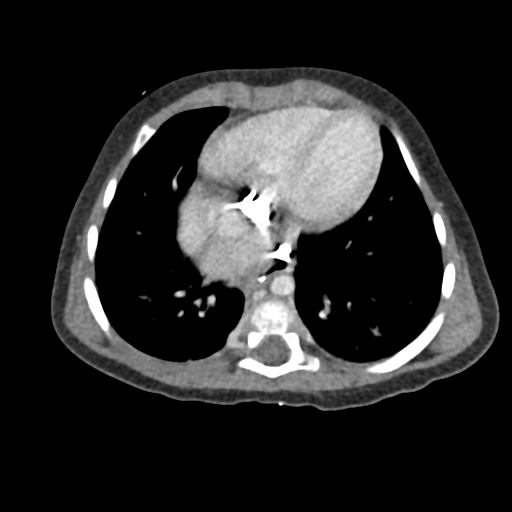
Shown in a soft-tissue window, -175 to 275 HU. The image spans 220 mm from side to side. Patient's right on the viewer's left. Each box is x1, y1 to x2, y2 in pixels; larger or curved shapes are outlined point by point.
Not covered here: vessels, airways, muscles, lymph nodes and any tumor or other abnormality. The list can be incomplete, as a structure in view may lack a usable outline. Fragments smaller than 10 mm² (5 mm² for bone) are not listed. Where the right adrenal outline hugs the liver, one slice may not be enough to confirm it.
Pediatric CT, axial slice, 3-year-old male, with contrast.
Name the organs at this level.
Spinal canal, right lung, left lung, heart, esophagus and liver.
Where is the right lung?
Outline [203, 108, 223, 108, 226, 113, 204, 138, 195, 158, 192, 179, 176, 199, 174, 241, 179, 256, 199, 279, 199, 287, 207, 290, 205, 295, 191, 303, 199, 318, 204, 318, 216, 306, 214, 288, 217, 286, 238, 292, 243, 304, 235, 325, 218, 349, 203, 357, 165, 359, 133, 345, 110, 321, 96, 282, 96, 254, 106, 216, 132, 161, 171, 118] with a hole [180, 167, 179, 192, 174, 195, 171, 178].
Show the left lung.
Outline [381, 126, 385, 126, 394, 137, 430, 210, 442, 251, 443, 276, 439, 304, 425, 328, 393, 355, 357, 363, 335, 357, 321, 348, 302, 323, 293, 300, 293, 253, 303, 234, 320, 232, 335, 225, 363, 203, 374, 184, 382, 158].
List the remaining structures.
Spinal canal: outline [268, 336, 278, 336, 283, 340, 286, 345, 287, 357, 280, 364, 266, 365, 259, 358, 258, 348, 261, 342]
Heart: outline [302, 106, 363, 112, 375, 125, 380, 145, 379, 168, 365, 199, 348, 216, 323, 228, 311, 229, 295, 223, 263, 190, 218, 179, 202, 167, 208, 148, 223, 131, 255, 116]
Esophagus: x1=248 y1=262 x2=277 y2=289
Liver: outline [198, 182, 220, 192, 252, 223, 265, 229, 269, 238, 269, 252, 259, 270, 238, 279, 211, 277, 201, 270, 185, 248, 178, 232, 180, 210, 192, 187]
Bones: outline [87, 278, 92, 282, 95, 288, 101, 308, 107, 320, 108, 327, 106, 331, 98, 323, 89, 307, 84, 291, 84, 281]; x1=87 y1=226 x2=97 y2=259; x1=103 y1=179 x2=116 y2=207; x1=133 y1=125 x2=154 y2=153; outline [267, 302, 282, 304, 287, 309, 291, 315, 291, 320, 287, 323, 285, 331, 287, 333, 293, 332, 298, 337, 299, 347, 304, 357, 299, 364, 305, 366, 310, 359, 316, 358, 319, 362, 316, 370, 296, 369, 275, 377, 269, 377, 239, 365, 242, 360, 251, 358, 265, 366, 275, 367, 286, 363, 290, 359, 291, 350, 283, 337, 278, 333, 268, 333, 254, 347, 248, 346, 248, 334, 259, 330, 252, 321, 252, 316, 257, 308]; outline [439, 314, 443, 314, 442, 322, 439, 329, 430, 341, 413, 357, 390, 371, 372, 372, 368, 370, 369, 368, 377, 364, 381, 364, 390, 359, 410, 344, 426, 329]; outline [397, 137, 399, 137, 402, 141, 415, 166, 419, 177, 419, 182, 416, 181, 406, 164]; x1=434 y1=213 x2=445 y2=244; x1=442 y1=263 x2=455 y2=297
Skin surface: outline [290, 66, 330, 68, 365, 78, 393, 94, 418, 120, 468, 214, 493, 286, 498, 322, 488, 348, 474, 363, 458, 373, 413, 391, 346, 409, 269, 403, 216, 404, 175, 399, 127, 384, 84, 362, 64, 344, 54, 327, 52, 287, 68, 219, 115, 125, 146, 94, 184, 76, 217, 69]